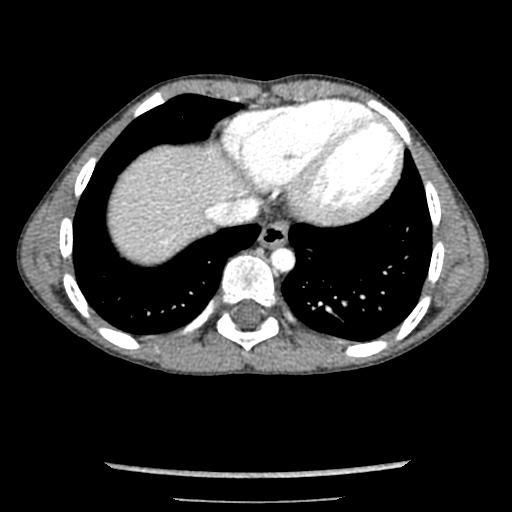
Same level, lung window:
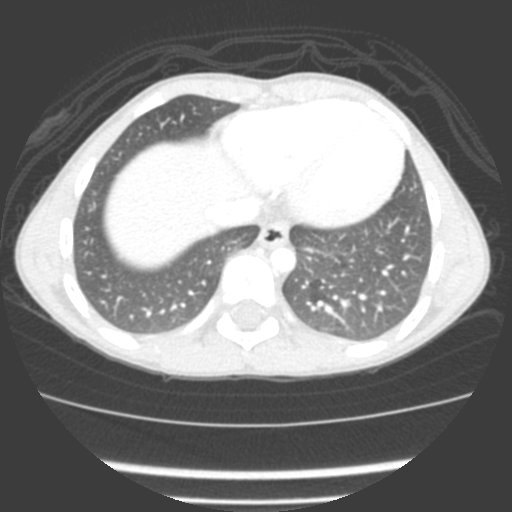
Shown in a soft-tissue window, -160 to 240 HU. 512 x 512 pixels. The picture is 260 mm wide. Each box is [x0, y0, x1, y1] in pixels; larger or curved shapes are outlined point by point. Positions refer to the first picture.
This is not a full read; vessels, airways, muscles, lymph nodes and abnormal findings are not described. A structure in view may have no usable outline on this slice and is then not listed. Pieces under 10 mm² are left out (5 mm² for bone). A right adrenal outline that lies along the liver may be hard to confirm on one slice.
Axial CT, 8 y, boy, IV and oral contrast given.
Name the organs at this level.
Spinal canal, right lung, left lung, heart, esophagus and liver.
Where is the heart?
Outline 330,100 360,104 380,116 399,141 401,159 390,192 375,209 350,222 321,224 291,213 240,174 226,153 223,135 231,122 247,114.
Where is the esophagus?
Outline 274,225 281,227 286,231 286,239 284,242 266,246 260,241 260,238 267,228.
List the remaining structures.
- Spinal canal: outline 245,300 253,301 262,311 261,319 256,324 251,326 240,325 237,322 234,315 236,308 241,302
- Right lung: outline 184,94 224,100 238,107 215,121 204,136 150,145 120,170 109,188 103,209 107,239 120,260 140,270 164,266 195,242 229,228 250,226 251,243 234,248 226,256 215,291 194,317 172,329 134,333 105,319 80,288 74,265 74,218 97,164 116,139 143,114
- Left lung: outline 407,154 421,181 431,224 429,264 415,304 398,323 369,339 350,339 311,327 293,311 282,293 282,285 297,261 296,250 290,241 290,229 296,224 322,229 342,228 369,217 392,196 402,178 with a hole 319,299 328,303 345,322 343,324 322,309 313,312 306,304 307,301 314,304
- Liver: outline 201,139 217,145 235,172 257,195 208,206 204,210 205,217 222,228 195,240 163,265 144,268 130,263 113,247 105,224 106,200 116,178 131,160 153,146
- Bones: outline 65,219 69,220 71,223 72,243 70,252 66,255 63,255 59,247 59,235 61,223; outline 66,275 70,276 73,279 76,288 86,302 86,316 82,314 75,306 66,291 64,285 64,277; [75, 158, 95, 194]; outline 103,329 110,329 128,335 137,344 137,347 134,349 129,349 116,345 102,335 101,330; [136, 93, 163, 114]; outline 210,303 212,304 211,311 205,320 198,326 191,329 187,329 208,307; outline 224,314 226,314 229,317 229,319 234,325 234,328 239,332 256,332 261,329 261,327 269,318 273,318 277,322 277,332 274,335 255,343 247,350 240,343 231,340 218,331 218,321; outline 248,256 259,258 270,269 273,282 272,295 274,299 268,300 272,302 269,305 262,304 252,297 243,297 235,302 224,300 226,293 222,282 226,267 232,260; outline 374,341 381,341 385,344 385,346 378,352 368,356 356,357 347,354 348,348 351,346; outline 370,100 379,103 398,118 404,125 408,133 408,141 404,140 391,124 391,122 383,114 368,105 368,102; outline 424,298 429,299 424,314 415,326 406,335 399,339 397,336 405,320; outline 428,183 432,185 440,203 440,218 436,224 432,220 428,206 426,195 426,186; outline 439,243 443,246 444,249 443,260 440,273 437,279 433,281 429,277 429,268 432,253 436,245
- Skin surface: outline 200,74 254,79 323,74 357,82 391,103 431,148 481,230 488,269 475,298 443,329 397,357 368,367 312,375 167,373 110,355 62,325 36,300 20,275 16,253 24,225 69,160 109,119 157,84